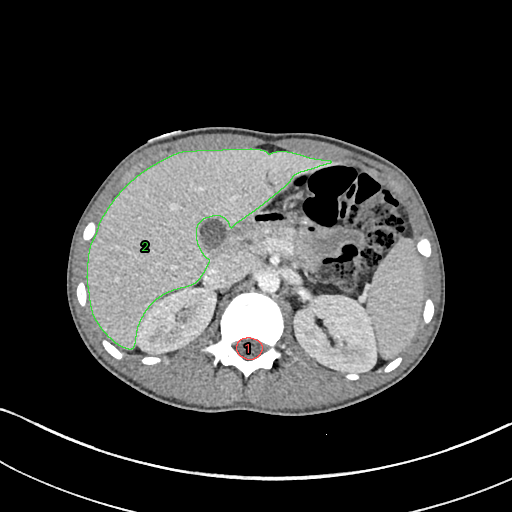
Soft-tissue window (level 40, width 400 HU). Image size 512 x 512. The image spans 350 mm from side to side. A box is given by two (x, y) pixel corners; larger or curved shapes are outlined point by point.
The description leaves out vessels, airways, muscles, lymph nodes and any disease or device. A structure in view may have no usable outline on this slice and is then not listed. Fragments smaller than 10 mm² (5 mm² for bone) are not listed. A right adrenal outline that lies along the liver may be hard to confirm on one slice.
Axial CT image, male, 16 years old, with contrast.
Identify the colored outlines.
1: spinal canal
2: liver
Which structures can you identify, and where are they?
The liver is at outline (250, 148) (269, 154) (287, 151) (331, 162) (295, 174) (283, 188) (231, 228) (219, 215) (204, 218) (197, 225) (196, 239) (209, 262) (200, 278) (191, 285) (163, 294) (148, 307) (137, 327) (133, 348) (115, 343) (92, 314) (86, 277) (90, 244) (109, 205) (137, 175) (173, 154). Right kidney: outline (193, 287) (209, 288) (216, 294) (215, 308) (207, 326) (190, 342) (173, 351) (152, 354) (141, 350) (138, 344) (138, 334) (147, 312) (167, 295). Gallbladder: (198, 217)-(229, 255). The duodenum is at outline (260, 210) (282, 210) (290, 215) (293, 223) (290, 225) (275, 227) (267, 231) (252, 244) (250, 250) (226, 250) (234, 228) (242, 221). Spinal canal at (236, 337)-(262, 359). Pancreas: (253, 226)-(296, 256). The large intestine is at outline (335, 163) (353, 166) (376, 179) (400, 202) (406, 222) (404, 234) (381, 259) (370, 280) (351, 292) (332, 283) (322, 283) (315, 272) (320, 260) (327, 255) (337, 255) (344, 243) (353, 242) (359, 247) (364, 241) (364, 233) (360, 229) (337, 224) (322, 227) (312, 222) (301, 208) (305, 191) (291, 184) (298, 174). The left kidney is at outline (330, 294) (355, 300) (369, 318) (375, 337) (376, 361) (367, 371) (350, 373) (326, 367) (311, 358) (295, 336) (293, 320) (296, 312) (315, 297). Small intestine: outline (302, 219) (325, 229) (341, 227) (360, 231) (363, 235) (363, 241) (359, 246) (352, 240) (343, 242) (339, 246) (339, 251) (337, 253) (323, 255) (318, 260) (314, 272) (312, 274) (308, 273) (299, 266) (294, 256) (298, 226). Spleen: outline (403, 237) (413, 242) (419, 256) (425, 280) (424, 299) (419, 325) (411, 341) (399, 355) (386, 358) (378, 347) (367, 301) (378, 267). Bones: (76, 283)-(86, 305); (83, 223)-(94, 240); (103, 340)-(122, 359); (142, 357)-(159, 364); outline (250, 292) (267, 296) (276, 303) (283, 320) (283, 329) (273, 345) (254, 337) (244, 337) (231, 343) (235, 352) (246, 361) (251, 361) (272, 348) (279, 354) (273, 360) (271, 367) (258, 368) (246, 376) (234, 365) (224, 365) (219, 359) (215, 364) (216, 357) (206, 349) (221, 340) (220, 322) (232, 300) (240, 294); (347, 374)-(358, 379); (384, 358)-(401, 372); (417, 239)-(430, 256); (423, 300)-(433, 322). Skin surface at outline (216, 126) (328, 136) (377, 154) (411, 181) (435, 230) (443, 263) (445, 297) (433, 341) (418, 363) (400, 380) (366, 399) (322, 413) (276, 415) (245, 409) (196, 411) (164, 403) (138, 391) (111, 373) (88, 349) (72, 317) (66, 287) (70, 247) (84, 210) (109, 174) (141, 145) (169, 132).